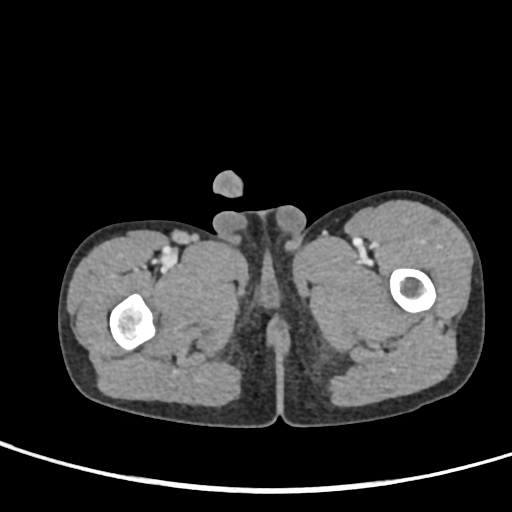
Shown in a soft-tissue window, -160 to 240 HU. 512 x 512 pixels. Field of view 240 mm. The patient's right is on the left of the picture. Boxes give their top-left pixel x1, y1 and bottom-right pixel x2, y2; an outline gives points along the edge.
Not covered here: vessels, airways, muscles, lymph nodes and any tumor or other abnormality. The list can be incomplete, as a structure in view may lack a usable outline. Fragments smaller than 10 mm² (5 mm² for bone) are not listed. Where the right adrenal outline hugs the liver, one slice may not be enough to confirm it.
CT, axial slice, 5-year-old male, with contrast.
On this slice:
| Label | Position |
|---|---|
| Gonads (testes) | outline [226, 211, 234, 211, 242, 214, 246, 221, 245, 226, 243, 228, 234, 229, 226, 232, 217, 231, 213, 226, 214, 217, 217, 214]; outline [285, 205, 291, 205, 295, 207, 305, 217, 305, 224, 303, 228, 297, 233, 285, 231, 280, 228, 277, 223, 277, 209] |
| Bones | outline [134, 294, 138, 295, 142, 299, 150, 311, 154, 332, 148, 339, 130, 349, 127, 349, 120, 345, 114, 338, 110, 328, 110, 315, 116, 306]; outline [401, 268, 418, 270, 425, 274, 430, 280, 435, 291, 435, 298, 432, 304, 426, 309, 420, 311, 408, 311, 403, 308, 393, 297, 390, 290, 390, 278, 394, 271] |
| Skin surface | outline [224, 176, 232, 176, 239, 185, 235, 201, 252, 209, 291, 203, 296, 209, 315, 216, 354, 200, 392, 190, 426, 194, 448, 207, 469, 232, 479, 255, 483, 276, 483, 343, 477, 363, 466, 381, 453, 393, 414, 411, 388, 419, 332, 428, 274, 424, 242, 431, 196, 429, 116, 411, 85, 396, 66, 369, 58, 334, 60, 289, 72, 255, 91, 234, 112, 224, 168, 220, 199, 226, 210, 222, 228, 205, 219, 189, 219, 181] |